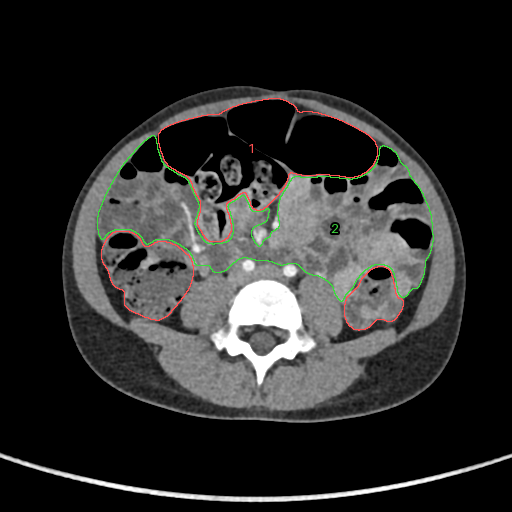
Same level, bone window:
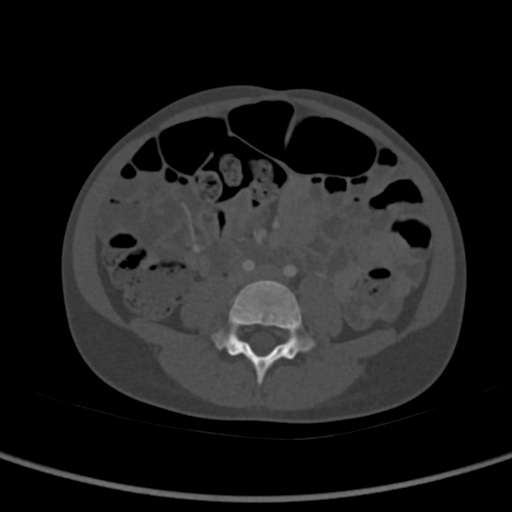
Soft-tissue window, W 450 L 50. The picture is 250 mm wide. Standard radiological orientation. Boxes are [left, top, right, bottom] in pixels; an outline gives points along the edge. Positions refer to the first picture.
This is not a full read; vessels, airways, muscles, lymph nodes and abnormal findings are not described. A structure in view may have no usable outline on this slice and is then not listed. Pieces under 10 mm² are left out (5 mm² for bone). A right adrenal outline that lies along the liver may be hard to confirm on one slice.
Axial CT, 5 y, girl, with contrast.
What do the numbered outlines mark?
1: large intestine
2: small intestine
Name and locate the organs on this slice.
The small intestine is at outline 151,135 156,138 163,163 188,180 199,204 195,226 202,238 213,244 231,237 233,224 227,206 241,195 245,196 253,211 269,209 267,220 251,231 259,246 279,225 279,199 292,177 356,178 375,165 380,146 391,148 420,188 431,214 433,241 419,286 401,297 392,270 386,265 375,264 359,276 340,301 326,280 305,272 295,263 280,265 243,257 226,270 214,272 208,265 196,265 185,248 168,239 156,239 146,244 130,229 115,229 101,239 97,216 104,196 123,163. Large intestine: outline 115,231 132,232 145,246 157,241 170,242 191,258 193,276 190,286 167,316 159,320 150,319 124,305 124,292 112,284 101,259 102,246; outline 268,98 286,100 300,112 318,112 358,128 375,141 376,159 366,172 354,177 291,172 279,194 260,210 252,208 243,192 226,204 231,223 228,237 222,241 209,241 197,225 200,201 192,184 185,175 164,161 158,133 181,120 218,114 238,104; outline 377,266 384,266 390,270 395,292 403,300 402,309 392,321 377,319 365,329 353,329 348,325 344,316 346,297 358,285 361,278 370,269. The skeleton is at outline 260,280 278,282 293,294 300,309 300,326 313,340 314,345 306,351 298,351 291,359 280,357 275,360 258,383 252,362 242,353 231,355 225,347 219,349 211,336 219,331 224,335 228,334 231,328 229,312 235,297 248,284 with a hole 253,323 286,328 290,331 290,337 265,356 258,356 235,333 238,325. Outer skin contour: outline 224,87 249,87 271,94 316,91 352,102 385,123 412,147 441,184 455,214 463,244 463,311 447,363 435,380 411,399 383,411 332,421 295,423 213,419 172,411 131,397 97,375 80,353 66,313 62,253 70,214 82,187 106,154 152,116 183,98.